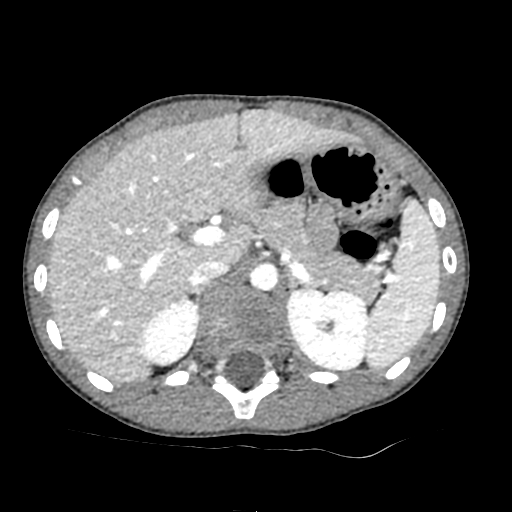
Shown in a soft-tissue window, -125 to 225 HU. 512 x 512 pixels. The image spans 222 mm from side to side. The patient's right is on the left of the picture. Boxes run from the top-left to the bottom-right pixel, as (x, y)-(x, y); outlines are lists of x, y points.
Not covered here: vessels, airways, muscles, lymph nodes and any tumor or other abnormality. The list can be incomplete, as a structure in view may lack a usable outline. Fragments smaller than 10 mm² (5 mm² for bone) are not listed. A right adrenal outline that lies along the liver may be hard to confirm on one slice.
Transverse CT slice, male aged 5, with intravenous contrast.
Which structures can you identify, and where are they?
The vertebral canal is at (225, 352)-(262, 386). Liver: outline (241, 110) (259, 110) (311, 122) (355, 136) (361, 142) (291, 151) (255, 162) (249, 170) (249, 182) (257, 192) (259, 213) (243, 255) (236, 263) (215, 259) (197, 261) (189, 271) (184, 296) (148, 320) (140, 331) (138, 346) (150, 368) (149, 374) (136, 382) (122, 382) (82, 364) (72, 354) (60, 332) (49, 293) (50, 252) (68, 206) (109, 160) (131, 142) (162, 130) with a hole (180, 224) (192, 230) (190, 242) (176, 237) (175, 230); area 71.1 cm². Gallbladder at (177, 226)-(191, 241). Spleen at outline (414, 198) (424, 208) (438, 245) (435, 311) (426, 332) (407, 353) (393, 363) (373, 370) (366, 360) (369, 320) (385, 291) (399, 279) (393, 261) (400, 249) (402, 218); area 13.8 cm². Stomach: outline (352, 144) (377, 154) (397, 175) (402, 198) (391, 214) (373, 221) (349, 222) (335, 205) (312, 194) (261, 204) (258, 190) (250, 178) (250, 172) (258, 162) (285, 154); area 15.0 cm². The pancreas is at outline (290, 198) (301, 198) (305, 201) (303, 233) (307, 243) (314, 250) (338, 252) (376, 278) (379, 289) (369, 304) (352, 291) (318, 282) (288, 247) (276, 250) (267, 241) (260, 229) (260, 218) (264, 209) (272, 202); area 8.5 cm². The small bowel is at (305, 203)-(337, 249); area 2.4 cm². Large bowel: outline (396, 211) (397, 215) (394, 225) (389, 229) (385, 229) (377, 233) (377, 248) (375, 254) (370, 259) (356, 259) (346, 255) (340, 250) (339, 236) (344, 226) (349, 224) (364, 224) (382, 220) (392, 216); area 2.9 cm². Right adrenal: (186, 287)-(204, 304). Right kidney: outline (183, 301) (191, 302) (198, 309) (197, 327) (191, 347) (183, 356) (168, 365) (157, 365) (148, 361) (144, 357) (140, 346) (140, 337) (143, 330) (160, 312); area 5.2 cm². The left kidney is at outline (299, 289) (314, 289) (324, 295) (333, 290) (343, 290) (358, 296) (364, 302) (364, 353) (355, 368) (327, 369) (313, 363) (302, 352) (292, 335) (287, 318) (290, 295); area 10.2 cm². Bone: (34, 265)-(47, 291); (42, 209)-(58, 238); (46, 320)-(62, 348); (87, 372)-(112, 391); (165, 371)-(188, 385); outline (270, 371) (273, 371) (278, 378) (276, 383) (278, 386) (258, 402) (253, 415) (249, 418) (236, 417) (234, 409) (230, 402) (221, 393) (213, 388) (213, 385) (216, 382) (215, 379) (218, 376) (221, 376) (227, 383) (231, 384) (238, 391) (247, 393) (261, 384) (264, 376); (309, 371)-(337, 383); (386, 357)-(409, 379); (428, 199)-(445, 227); (433, 302)-(445, 330); (442, 247)-(456, 272). Body surface (skin): outline (184, 94) (295, 95) (348, 103) (388, 125) (438, 177) (449, 193) (464, 229) (469, 262) (467, 292) (449, 342) (430, 369) (411, 388) (385, 404) (306, 433) (184, 439) (153, 435) (117, 421) (78, 396) (53, 371) (33, 336) (23, 295) (24, 249) (36, 208) (66, 162) (95, 136) (145, 104).